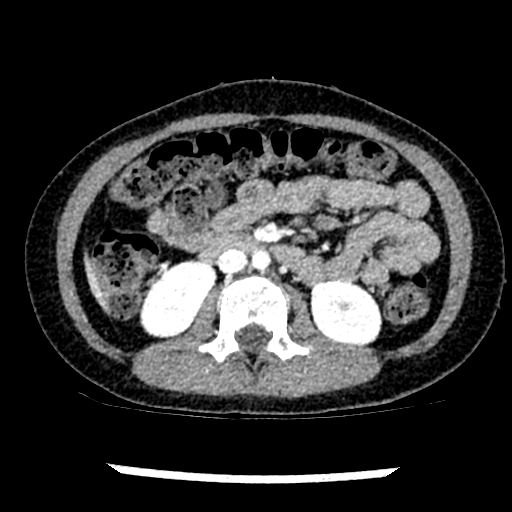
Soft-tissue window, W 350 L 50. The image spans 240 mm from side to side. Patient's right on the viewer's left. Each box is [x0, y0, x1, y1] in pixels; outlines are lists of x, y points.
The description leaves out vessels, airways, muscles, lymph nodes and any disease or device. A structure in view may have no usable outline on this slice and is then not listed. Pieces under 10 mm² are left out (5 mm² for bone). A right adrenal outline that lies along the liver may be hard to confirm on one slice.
CT, axial slice, girl, 7 years old, contrast-enhanced.
Anatomy:
| Organ or tissue | Where |
|---|---|
| Vertebral canal | outline 247,328 258,328 264,333 265,340 260,349 256,351 250,351 242,345 241,335 242,332 |
| Liver | outline 84,251 89,260 99,291 109,311 109,315 98,304 89,289 84,267; area 1.1 cm² |
| Duodenum | outline 232,232 243,232 248,234 259,242 265,244 266,247 250,253 243,252 237,249 225,250 219,253 209,264 203,263 197,259 199,253 216,239; area 2.4 cm² |
| Small bowel | outline 312,174 363,179 389,186 405,178 416,181 428,192 430,204 423,216 408,218 426,222 436,233 441,243 436,260 431,265 422,264 407,275 392,271 387,281 372,286 361,280 325,279 310,288 268,250 274,244 292,243 327,260 344,248 348,229 364,223 379,211 402,216 393,205 343,211 320,203 319,210 314,213 275,213 258,219 249,230 223,233 195,253 168,246 146,228 148,211 156,205 163,205 183,181 204,189 209,182 220,180 227,185 229,202 233,203 235,190 243,182 263,177 275,186 280,179; area 40.7 cm² |
| Large bowel | outline 108,227 149,232 157,238 160,245 158,258 147,270 141,282 141,304 127,319 117,319 112,315 91,262 95,241 101,230; outline 242,125 255,127 265,136 272,129 315,126 329,136 342,138 344,146 359,138 378,140 395,152 395,166 383,181 349,177 343,163 333,166 321,164 300,170 290,167 283,173 266,167 258,176 246,180 239,180 233,173 201,182 182,179 158,202 137,210 110,197 108,188 111,183 158,144 202,130 226,131; outline 419,271 423,272 428,279 429,310 424,316 406,324 396,325 389,322 383,312 386,300 404,279; area 40.7 cm² |
| Right kidney | outline 187,262 200,263 212,269 215,274 214,283 192,322 184,331 169,337 152,335 145,329 141,317 146,297 161,277 174,267; area 8.3 cm² |
| Left kidney | outline 323,282 353,284 373,298 380,313 380,328 373,341 364,344 341,342 330,338 318,328 312,314 311,296 314,287; area 7.8 cm² |
| Bone | outline 254,276 264,278 280,289 286,301 287,335 294,343 306,348 306,353 284,359 270,351 268,344 272,333 254,321 235,331 237,348 222,360 200,349 213,341 218,334 220,301 224,292 235,282 |
| Body surface (skin) | outline 249,79 324,84 372,102 436,137 475,176 497,217 505,249 507,276 497,311 485,335 466,360 447,376 403,399 361,409 313,416 199,414 147,407 118,398 83,377 52,346 32,307 24,264 29,223 49,183 80,150 112,128 200,90 |